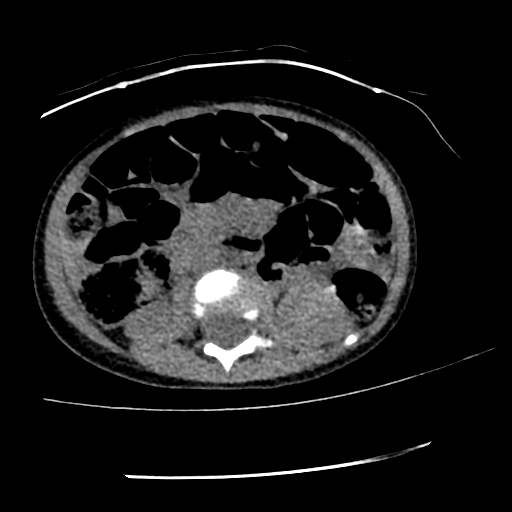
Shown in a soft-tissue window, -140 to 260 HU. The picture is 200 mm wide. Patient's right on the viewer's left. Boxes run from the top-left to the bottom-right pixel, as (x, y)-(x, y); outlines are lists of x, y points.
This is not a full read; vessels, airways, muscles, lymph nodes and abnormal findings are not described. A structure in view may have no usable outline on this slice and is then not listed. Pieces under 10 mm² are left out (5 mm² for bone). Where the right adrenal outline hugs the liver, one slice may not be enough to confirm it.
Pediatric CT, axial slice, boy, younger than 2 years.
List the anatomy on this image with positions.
[{"structure": "liver", "location": ["outline (61, 234) (76, 249) (82, 262) (81, 274) (77, 283) (73, 287) (70, 284) (64, 266) (60, 243)"], "area": "area 1.1 cm²"},
{"structure": "small bowel", "location": ["outline (220, 108) (299, 118) (327, 128) (351, 143) (369, 161) (383, 186) (394, 221) (394, 248) (363, 261) (335, 265) (327, 280) (326, 294) (274, 294) (265, 288) (253, 275) (265, 242) (259, 235) (244, 232) (230, 232) (211, 245) (174, 255) (151, 245) (86, 266) (78, 248) (63, 231) (61, 219) (72, 193) (98, 154) (114, 141) (146, 126)"], "area": "area 63.8 cm²"},
{"structure": "large bowel", "location": ["outline (149, 248) (163, 251) (171, 260) (175, 278) (173, 289) (167, 296) (134, 310) (117, 328) (103, 329) (78, 303) (78, 286) (85, 270)", "outline (389, 253) (394, 254) (395, 261) (385, 297) (373, 316) (365, 323) (360, 324) (351, 310) (330, 293) (328, 286) (332, 272) (343, 264) (358, 265)"], "area": "area 12.5 cm²"},
{"structure": "right kidney", "location": ["(122, 302)-(172, 337)"], "area": "area 1.9 cm²"},
{"structure": "vertebral canal", "location": ["(206, 313)-(250, 349)"]},
{"structure": "duodenum", "location": ["(219, 234)-(263, 257)"], "area": "area 1.1 cm²"},
{"structure": "left kidney", "location": ["outline (302, 295) (324, 296) (336, 301) (353, 316) (354, 328) (343, 338) (323, 347) (303, 349) (286, 343) (276, 329) (277, 307) (285, 297)"], "area": "area 5.3 cm²"},
{"structure": "bone", "location": ["outline (220, 269) (234, 273) (239, 277) (237, 280) (237, 290) (229, 296) (225, 296) (220, 300) (216, 300) (214, 302) (199, 302) (198, 303) (204, 309) (202, 314) (199, 316) (194, 311) (196, 308) (194, 305) (199, 302) (195, 296) (195, 287) (198, 281) (204, 275) (209, 272)", "outline (252, 335) (265, 341) (269, 340) (271, 344) (265, 346) (257, 345) (253, 351) (238, 356) (227, 370) (216, 357) (204, 352) (204, 346) (207, 343) (212, 343) (224, 350) (230, 350)", "(244, 310)-(257, 319)", "(345, 335)-(356, 344)"]},
{"structure": "body surface (skin)", "location": ["outline (251, 96) (273, 98) (306, 108) (352, 130) (395, 171) (409, 201) (417, 238) (415, 275) (397, 322) (374, 348) (342, 369) (312, 381) (273, 389) (166, 389) (131, 381) (86, 361) (52, 330) (40, 308) (34, 287) (34, 236) (52, 185) (81, 152) (113, 126) (137, 112) (172, 102) (234, 101)"]}]